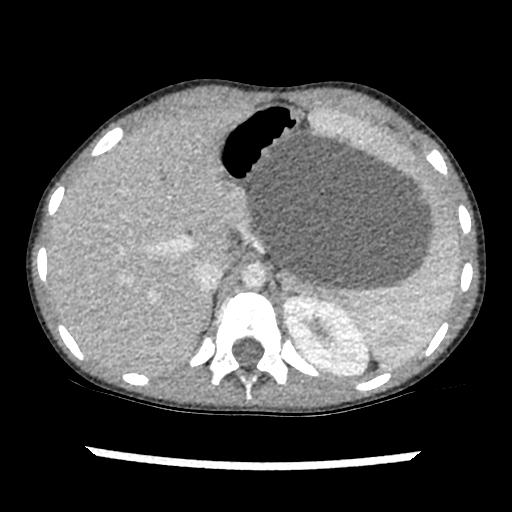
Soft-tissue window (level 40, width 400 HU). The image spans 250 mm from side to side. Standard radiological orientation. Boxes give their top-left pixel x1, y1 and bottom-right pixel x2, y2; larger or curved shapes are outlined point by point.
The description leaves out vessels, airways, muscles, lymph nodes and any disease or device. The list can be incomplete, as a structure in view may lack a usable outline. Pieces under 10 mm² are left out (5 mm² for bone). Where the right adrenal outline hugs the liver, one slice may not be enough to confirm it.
Pediatric CT, axial slice, female aged 4, with intravenous contrast.
Outlined structures:
Liver: outline [247, 108, 251, 109, 225, 129, 215, 148, 215, 162, 226, 185, 218, 205, 229, 228, 230, 240, 219, 282, 207, 295, 191, 354, 178, 369, 167, 375, 128, 373, 104, 367, 82, 350, 68, 330, 50, 286, 50, 235, 56, 214, 70, 187, 92, 163, 150, 121, 190, 111]; area 87.1 cm²
Right adrenal: x1=202 y1=294 x2=212 y2=330
Stomach: outline [274, 102, 295, 107, 301, 115, 300, 125, 264, 154, 245, 181, 241, 183, 230, 181, 223, 174, 217, 159, 218, 146, 222, 137, 239, 119, 261, 106]; area 9.2 cm²
Pancreas: x1=221 y1=186 x2=247 y2=221; area 1.8 cm²
Vertebral canal: x1=232 y1=337 x2=263 y2=365
Spleen: outline [314, 107, 330, 107, 351, 113, 400, 140, 433, 170, 453, 210, 459, 237, 459, 268, 450, 307, 428, 343, 410, 360, 393, 369, 383, 370, 376, 363, 346, 307, 352, 296, 318, 289, 289, 277, 271, 260, 250, 225, 247, 193, 250, 177, 272, 149, 296, 132, 308, 128, 307, 115]; area 85.2 cm²
Left adrenal: outline [275, 274, 279, 274, 282, 279, 294, 290, 306, 292, 308, 294, 306, 295, 289, 291, 286, 294, 285, 298, 281, 301, 281, 285, 277, 280]
Left kidney: outline [293, 295, 328, 300, 347, 313, 368, 352, 368, 364, 361, 374, 342, 376, 329, 373, 319, 369, 303, 356, 284, 320, 284, 303]; area 11.6 cm²
Bone: x1=37 y1=248 x2=47 y2=281; x1=48 y1=187 x2=64 y2=214; x1=58 y1=325 x2=83 y2=359; outline [115, 128, 119, 128, 122, 131, 121, 138, 108, 150, 98, 155, 93, 155, 92, 152, 97, 143, 109, 131]; x1=123 y1=373 x2=148 y2=385; outline [242, 292, 261, 295, 271, 304, 280, 335, 280, 346, 289, 340, 300, 356, 316, 370, 317, 375, 306, 374, 283, 358, 281, 360, 287, 368, 286, 379, 284, 383, 279, 383, 269, 372, 258, 369, 257, 364, 264, 354, 264, 347, 252, 335, 239, 337, 233, 342, 231, 351, 238, 366, 226, 373, 217, 384, 212, 382, 214, 372, 210, 368, 216, 354, 215, 348, 204, 362, 196, 366, 190, 364, 207, 337, 214, 345, 216, 343, 221, 323, 219, 320, 229, 299]; x1=240 y1=376 x2=255 y2=399; x1=356 y1=373 x2=390 y2=390; x1=425 y1=323 x2=448 y2=355; x1=426 y1=150 x2=446 y2=174; x1=458 y1=205 x2=470 y2=233; x1=460 y1=263 x2=472 y2=291
Body surface (skin): outline [196, 79, 272, 87, 326, 81, 361, 84, 402, 104, 446, 145, 477, 203, 486, 269, 481, 305, 471, 327, 434, 370, 393, 395, 337, 413, 311, 416, 205, 414, 153, 407, 113, 395, 80, 376, 59, 355, 35, 313, 26, 274, 29, 235, 42, 195, 65, 161, 113, 115, 156, 90]